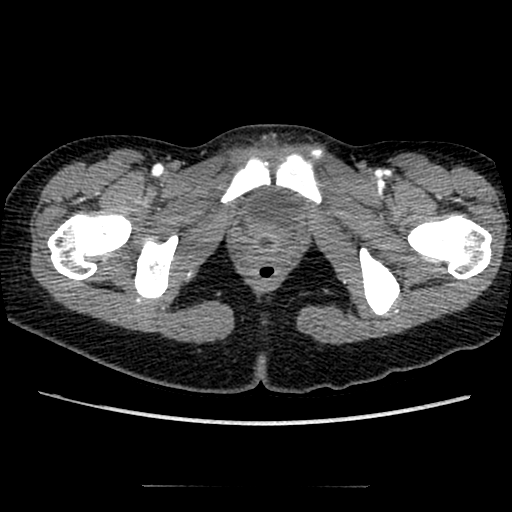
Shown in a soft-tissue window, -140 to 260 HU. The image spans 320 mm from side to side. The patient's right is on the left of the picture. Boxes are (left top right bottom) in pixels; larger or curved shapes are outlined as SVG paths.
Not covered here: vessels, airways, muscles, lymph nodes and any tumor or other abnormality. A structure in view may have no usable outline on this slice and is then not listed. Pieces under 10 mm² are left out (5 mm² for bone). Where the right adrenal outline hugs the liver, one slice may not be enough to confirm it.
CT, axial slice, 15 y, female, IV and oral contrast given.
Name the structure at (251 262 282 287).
Rectum.
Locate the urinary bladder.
Outline M267 186H277L289 190L299 195L304 203V216L298 228L282 246L274 251H266L257 247L249 235L245 220L246 200L258 188Z.
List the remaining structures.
- Right proximal femur: outline M75 215L89 218L120 215L130 224L129 236L121 246L103 253L83 256L85 261L93 262L96 269L92 275L82 280L62 275L55 269L47 243L58 227Z
- Left proximal femur: outline M455 215L474 222L492 237L487 265L478 273L464 279H460L448 271L447 267L450 262L448 260L421 253L407 241L408 236L417 225L445 220Z
- Other bones: (84 255 93 261); (134 236 177 297); outline M251 159H257L266 164L269 173V182L249 189L233 199L224 202L222 200V197L230 186L234 177L239 171L245 167Z; outline M291 155L299 156L311 166L313 177L321 198L319 202H316L289 187L277 184V171L279 167Z; (360 249 399 314)
- Skin surface: outline M253 124L305 126L350 144L387 140L445 141L466 146L486 156L495 168L510 213V297L496 335L475 349L457 353L427 367L344 389L278 393L259 388L240 393H197L125 375L13 323L1 297V214L15 184L41 158L68 142L91 136L127 134L192 146L228 130Z